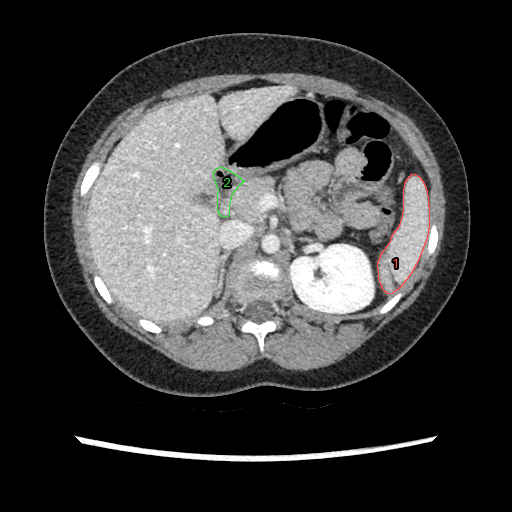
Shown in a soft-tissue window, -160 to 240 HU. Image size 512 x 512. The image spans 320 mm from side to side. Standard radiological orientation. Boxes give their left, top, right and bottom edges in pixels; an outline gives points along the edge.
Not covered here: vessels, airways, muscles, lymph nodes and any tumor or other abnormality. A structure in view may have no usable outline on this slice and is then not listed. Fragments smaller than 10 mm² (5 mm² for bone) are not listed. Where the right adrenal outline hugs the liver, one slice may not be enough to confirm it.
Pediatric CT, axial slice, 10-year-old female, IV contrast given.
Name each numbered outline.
1: spleen
2: duodenum
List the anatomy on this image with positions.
- Liver: outline (274, 85) (294, 85) (299, 91) (278, 104) (241, 139) (234, 139) (222, 127) (224, 160) (212, 171) (216, 191) (200, 190) (191, 197) (194, 204) (209, 209) (219, 219) (218, 254) (208, 304) (192, 318) (169, 322) (146, 319) (129, 311) (106, 288) (86, 231) (92, 194) (113, 149) (140, 117) (166, 104) (201, 94) (209, 94) (216, 101) (229, 92)
- Gallbladder: left=193, top=192, right=216, bottom=210
- Duodenum: outline (218, 167) (223, 167) (244, 180) (237, 187) (231, 196) (228, 216) (221, 216) (217, 210) (218, 189) (214, 181) (213, 171)
- Right adrenal: outline (223, 253) (229, 253) (229, 257) (225, 262) (223, 286) (218, 297) (216, 298) (214, 296) (216, 291) (213, 288) (216, 278) (218, 260) (220, 255)
- Stomach: outline (298, 96) (314, 100) (321, 107) (324, 133) (321, 142) (314, 149) (278, 169) (246, 179) (224, 167) (228, 149) (248, 136) (278, 106)
- Pancreas: left=230, top=176, right=274, bottom=224
- Vertebral canal: left=242, top=300, right=276, bottom=323
- Small bowel: outline (370, 140) (385, 141) (391, 148) (393, 170) (385, 183) (394, 189) (394, 204) (380, 202) (377, 206) (380, 218) (376, 224) (359, 229) (346, 226) (329, 241) (318, 239) (312, 231) (296, 233) (290, 225) (282, 193) (284, 172) (304, 160) (333, 163) (344, 148) (361, 148)
- Left kidney: outline (337, 242) (356, 246) (366, 254) (372, 271) (374, 293) (369, 303) (360, 309) (346, 313) (327, 313) (313, 309) (301, 301) (293, 288) (289, 267) (296, 257) (317, 256) (326, 247)
- Large bowel: left=323, top=99, right=392, bottom=146; outline (382, 204) (387, 205) (395, 212) (395, 222) (392, 229) (386, 235) (383, 242) (380, 244) (375, 244) (368, 239) (367, 232) (369, 229) (376, 226) (381, 220) (382, 213) (379, 207)
- Spleen: outline (411, 174) (419, 176) (427, 190) (428, 234) (419, 259) (408, 278) (394, 292) (386, 293) (378, 279) (377, 263) (380, 254) (400, 223) (403, 211) (404, 183)
- Bone: outline (95, 164) (97, 164) (99, 168) (98, 174) (87, 191) (82, 194) (82, 181) (84, 179) (86, 172); left=94, top=276, right=111, bottom=302; left=140, top=319, right=160, bottom=333; left=198, top=316, right=212, bottom=325; outline (248, 321) (253, 322) (255, 324) (262, 324) (266, 321) (272, 321) (276, 325) (274, 330) (267, 332) (263, 337) (262, 349) (260, 348) (258, 339) (253, 333) (245, 332) (242, 330) (242, 326); left=252, top=261, right=278, bottom=277; left=380, top=294, right=400, bottom=313; left=427, top=226, right=438, bottom=252
- Body surface (skin): outline (239, 32) (318, 38) (348, 46) (379, 60) (403, 78) (436, 112) (453, 137) (463, 162) (469, 197) (469, 241) (455, 288) (427, 329) (398, 359) (377, 373) (343, 387) (306, 391) (265, 385) (214, 397) (188, 397) (152, 389) (120, 370) (88, 338) (66, 309) (50, 273) (44, 245) (46, 187) (58, 148) (79, 114) (111, 79) (141, 58) (196, 38)